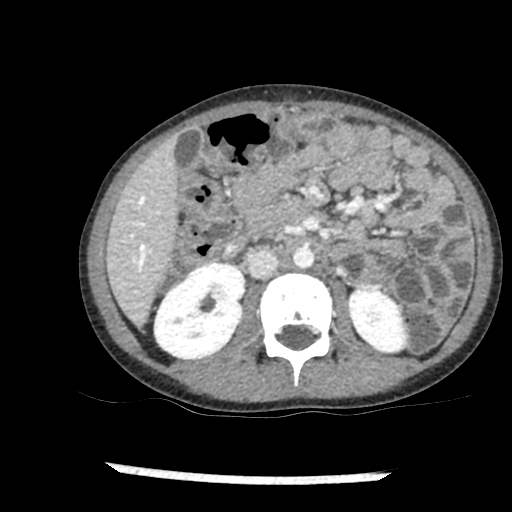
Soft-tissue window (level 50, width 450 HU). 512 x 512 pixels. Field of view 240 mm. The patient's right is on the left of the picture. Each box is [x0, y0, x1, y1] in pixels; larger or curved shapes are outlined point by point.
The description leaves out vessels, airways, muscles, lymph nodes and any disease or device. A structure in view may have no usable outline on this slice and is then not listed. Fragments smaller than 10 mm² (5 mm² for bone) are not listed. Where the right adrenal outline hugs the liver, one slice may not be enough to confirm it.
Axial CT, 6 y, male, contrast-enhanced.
Outlined structures:
| Organ or tissue | Where |
|---|---|
| Liver | outline 171,134 174,134 171,160 178,206 176,228 147,317 142,326 137,326 125,314 110,286 105,265 106,243 114,212 130,178 147,155 |
| Right kidney | outline 213,263 228,264 241,272 245,282 243,294 238,300 241,316 230,339 221,349 198,359 180,359 165,351 154,337 157,311 169,290 180,284 190,272 |
| Large intestine | outline 278,105 331,112 339,122 333,132 285,157 259,163 239,174 224,176 221,184 241,218 240,232 218,260 193,268 160,297 157,296 156,290 171,257 179,223 178,174 190,170 203,152 206,137 202,125 213,119; outline 457,295 464,296 465,302 459,316 442,341 424,353 415,354 410,352 407,348 408,340 403,312 418,308 439,306 |
| Gallbladder | [173, 126, 204, 172] |
| Duodenum | outline 259,234 283,235 290,238 309,237 326,246 328,250 324,254 318,253 308,241 303,242 286,254 281,254 271,247 256,247 247,254 246,265 243,270 231,263 227,263 227,260 236,254 240,246 246,239 |
| Small intestine | outline 342,121 365,126 384,125 408,137 414,145 426,150 433,163 451,181 467,207 473,230 475,265 468,293 454,293 434,305 409,306 378,288 348,285 343,278 345,266 329,266 321,260 330,251 326,240 332,230 313,215 307,215 301,223 287,224 280,233 261,231 238,241 244,219 232,199 233,180 257,166 281,160 323,141 338,129 |
| Left kidney | outline 357,289 376,290 394,300 405,329 406,345 404,349 396,353 384,353 372,347 361,337 354,326 348,308 349,297 |
| Bones | outline 291,274 305,274 320,281 327,289 333,312 327,331 327,351 323,355 306,360 297,378 287,359 267,353 259,312 262,296 268,286 274,280 with a hole 287,324 314,325 322,332 322,336 302,350 292,350 274,337 275,330 |
| Skin surface | outline 261,84 336,88 391,106 442,137 464,159 482,185 495,214 501,242 501,285 495,311 470,355 451,373 423,391 397,401 351,409 290,409 255,413 216,411 175,401 150,389 109,354 95,333 82,298 78,259 84,224 107,173 134,142 168,118 215,95 |